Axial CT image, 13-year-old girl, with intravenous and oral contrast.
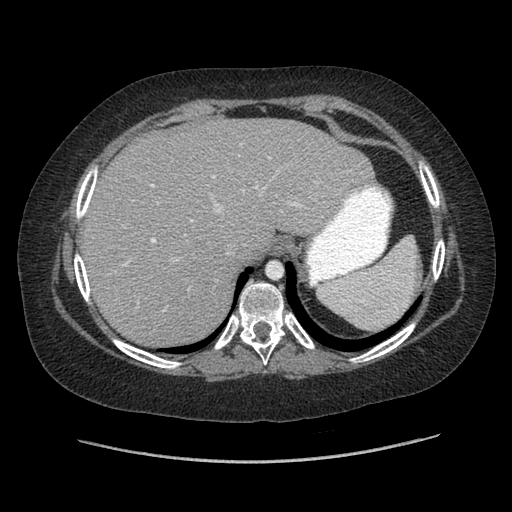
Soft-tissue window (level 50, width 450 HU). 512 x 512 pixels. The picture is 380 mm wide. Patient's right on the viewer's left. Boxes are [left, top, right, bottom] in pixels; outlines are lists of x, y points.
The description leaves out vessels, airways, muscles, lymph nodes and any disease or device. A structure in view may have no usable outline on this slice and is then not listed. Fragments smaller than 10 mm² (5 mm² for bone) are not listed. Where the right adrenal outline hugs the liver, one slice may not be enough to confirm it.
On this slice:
Spinal canal: [254, 322, 270, 336]
Right lung: outline 210,336 212,336 212,338 207,343 193,351 178,353 172,352 170,350 181,346 189,346 201,342; [236, 269, 250, 292]
Left lung: outline 288,263 291,264 295,271 295,293 303,309 316,325 331,336 342,340 361,340 387,330 394,325 399,324 398,327 377,343 354,351 344,351 321,343 304,328 288,302 286,296 286,265
Esophagus: [270, 234, 290, 256]
Liver: outline 222,118 281,118 309,124 364,154 375,177 369,183 355,186 312,233 298,235 275,230 264,256 246,264 238,273 227,313 205,337 165,347 140,345 111,326 92,293 83,232 95,188 113,159 138,137 161,128
Spleen: outline 410,234 414,237 417,249 417,285 410,304 392,324 373,331 361,329 318,299 316,291 320,284 379,262 402,238
Stomach: outline 365,185 382,188 392,201 385,248 375,260 363,267 322,281 316,286 310,285 305,266 308,242 334,216 348,195
Bones: outline 77,255 82,260 86,270 89,284 89,294 87,300 83,296 76,279 74,259; outline 92,167 95,167 97,169 94,189 85,212 78,217 76,212 78,194 88,174 88,170; outline 114,340 120,341 147,352 163,360 177,362 178,365 174,367 160,367 157,365 146,363 122,351 115,344; outline 232,316 236,317 238,320 237,328 230,339 224,345 219,348 216,348 215,346; [240, 283, 284, 363]; outline 287,314 291,314 306,333 313,345 312,348 306,347 302,344 289,328 284,321; outline 411,324 413,324 411,332 402,342 394,348 381,355 364,361 352,360 352,358 356,358 367,353; outline 422,163 426,164 429,167 429,172 433,178 438,192 439,203 436,206 434,206 429,200 422,182 419,171 419,166; [432, 241, 444, 279]
Skin surface: outline 285,66 338,66 388,78 418,98 455,141 481,188 495,247 493,295 475,343 446,377 418,393 296,421 224,423 182,419 111,409 70,392 47,372 32,347 18,275 18,238 22,216 32,187 45,164 93,109 133,82 177,70 277,69